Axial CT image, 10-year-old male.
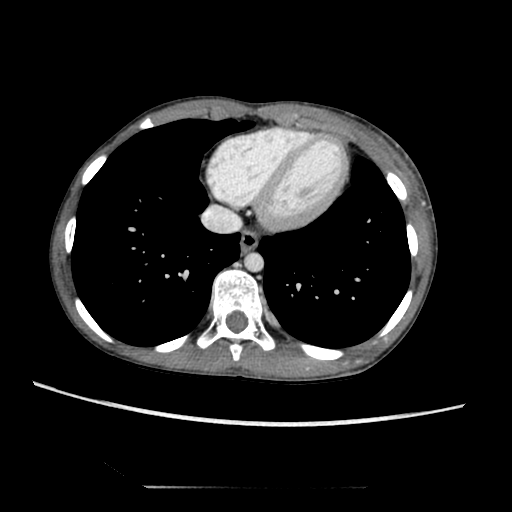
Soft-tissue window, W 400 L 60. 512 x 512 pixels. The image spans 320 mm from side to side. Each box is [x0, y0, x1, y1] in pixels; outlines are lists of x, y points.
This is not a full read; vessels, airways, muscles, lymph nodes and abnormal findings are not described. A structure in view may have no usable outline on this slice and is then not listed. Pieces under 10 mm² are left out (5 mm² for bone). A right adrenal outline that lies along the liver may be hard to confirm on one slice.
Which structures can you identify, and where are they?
Right lung: outline 179,120 234,120 250,124 246,129 224,135 206,150 197,173 207,197 207,204 197,215 199,222 213,234 237,234 239,255 214,275 207,306 192,329 162,343 133,345 103,329 78,294 72,274 76,216 84,189 117,148 143,130 with a hole 185,268 190,274 183,281 177,273
Heart: outline 271,126 334,136 343,144 348,159 347,179 337,197 311,220 282,230 268,229 249,208 237,207 217,198 210,191 205,174 210,155 223,140
Spinal canal: outline 233,311 239,311 248,318 247,327 239,332 231,331 225,325 225,319 227,315
Esophagus: outline 244,229 254,232 257,236 257,242 254,248 248,252 242,252 240,244
Left lung: outline 358,158 377,168 399,203 409,251 409,282 393,312 372,335 352,345 323,347 289,333 270,308 264,292 266,263 258,247 265,236 273,238 277,234 301,230 326,212 353,185 352,168
Skeleton: outline 73,218 75,220 73,240 70,250 67,251 65,246 65,229 68,222; outline 77,300 82,304 99,328 111,340 110,341 104,339 97,334 84,321 76,308; outline 101,156 105,158 103,163 92,177 86,183 83,183 82,178 84,172 94,160; [140, 118, 152, 127]; outline 184,336 186,338 182,344 174,350 168,352 160,352 156,349 158,346 162,344; outline 229,270 244,272 255,281 261,304 259,319 264,330 273,341 274,346 271,349 265,350 252,339 225,336 217,338 205,347 198,344 200,336 214,320 215,281 221,273 with a hole 235,309 242,311 248,319 248,325 238,334 232,332 225,324 226,316; [230, 344, 241, 360]; outline 303,345 310,345 319,348 336,350 340,352 341,355 331,360 320,360 308,355 303,349; outline 409,291 411,292 410,303 402,317 387,333 381,335 390,318; outline 389,173 392,173 397,176 404,185 406,190 406,196 404,199 399,198 388,183 387,176; outline 408,225 410,225 413,228 417,237 418,247 417,252 414,255 411,253 408,244
Outer skin contour: outline 193,96 221,96 247,102 296,100 345,110 385,132 417,168 435,219 435,270 423,305 408,331 367,370 337,381 303,384 163,373 109,356 92,344 68,318 52,283 49,243 54,220 70,185 86,161 134,119 162,103